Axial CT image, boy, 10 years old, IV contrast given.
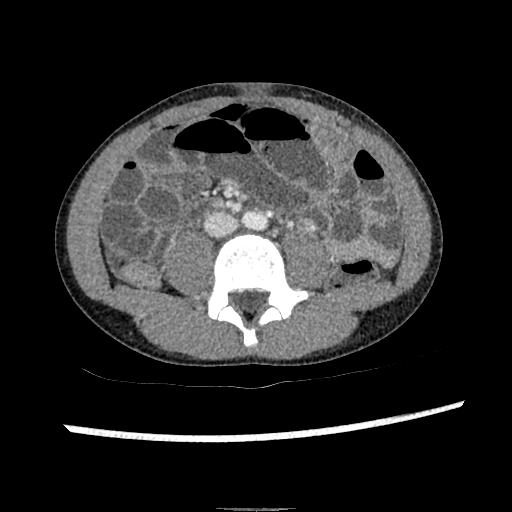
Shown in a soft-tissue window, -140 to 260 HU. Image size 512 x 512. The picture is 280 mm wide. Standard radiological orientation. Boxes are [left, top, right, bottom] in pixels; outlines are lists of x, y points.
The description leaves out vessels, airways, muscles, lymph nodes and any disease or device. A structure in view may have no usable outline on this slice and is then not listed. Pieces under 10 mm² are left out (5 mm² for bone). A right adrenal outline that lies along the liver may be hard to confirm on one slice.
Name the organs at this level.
Small intestine and large intestine.
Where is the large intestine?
At [117, 260, 161, 290]; [323, 258, 378, 293].
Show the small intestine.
Outline 236,102 269,104 335,126 354,137 378,160 396,193 403,222 401,255 392,269 385,269 369,257 338,260 325,248 320,232 311,223 293,216 282,216 267,208 246,209 244,205 250,197 234,177 227,176 211,179 199,193 210,202 211,209 204,216 201,227 184,229 180,233 163,268 132,258 121,263 114,274 111,272 101,240 101,209 120,166 154,130.
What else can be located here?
Skeleton: outline 248,234 267,239 275,246 282,259 288,286 295,291 305,291 308,295 293,306 286,318 261,324 260,318 271,307 268,302 270,292 261,288 229,291 227,304 237,313 246,329 254,330 257,341 247,346 243,341 243,331 235,324 209,316 208,302 214,290 214,266 220,250 231,239
Outer skin contour: outline 224,82 295,84 347,102 374,120 399,144 427,184 441,223 441,258 437,273 417,309 379,341 348,355 309,365 179,365 143,355 108,335 86,316 66,289 56,260 56,221 63,198 87,159 118,127 155,103 189,88